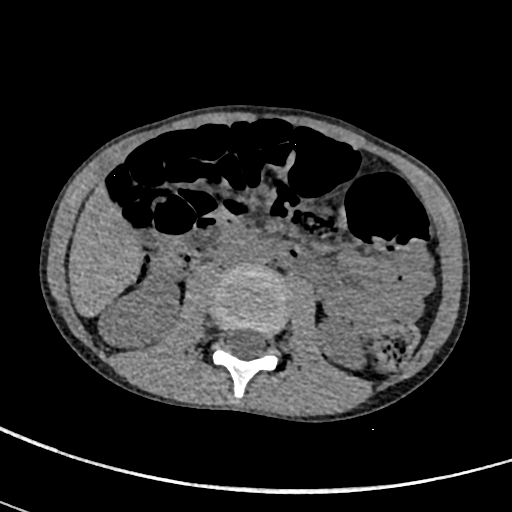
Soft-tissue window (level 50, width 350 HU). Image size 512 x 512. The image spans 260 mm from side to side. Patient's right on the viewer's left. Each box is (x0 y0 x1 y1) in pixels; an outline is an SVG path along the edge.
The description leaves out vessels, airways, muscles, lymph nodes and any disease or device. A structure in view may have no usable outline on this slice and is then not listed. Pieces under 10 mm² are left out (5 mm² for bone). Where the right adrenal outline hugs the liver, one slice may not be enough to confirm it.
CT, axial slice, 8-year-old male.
Structures:
- Liver: outline M99 184L139 246L141 261L133 279L97 313L85 319L76 310L70 294L69 254L78 218Z
- Right kidney: outline M162 283L174 284L179 291L177 315L168 331L158 341L144 347L121 348L106 343L97 328L101 313L111 303L130 292Z
- Small intestine: outline M262 115L301 122L347 140L361 151L363 164L359 171L331 195L311 201L287 183L280 182L266 196L263 211L292 230L329 242H351L370 256L429 250L435 261L436 284L424 299L425 309L417 320L360 337L345 322L323 310L316 290L306 279L255 260H235L224 264L209 261L186 241L198 222L199 214L176 191L165 193L154 201L148 233L136 235L130 230L112 204L102 180L128 150L150 136L173 128Z
- Large intestine: (133 235 198 287); (153 193 197 237); outline M377 169L399 170L423 200L433 227V241L428 246L402 253H369L352 240L324 238L297 229L266 210L274 189L285 184L317 209L341 217L342 198L350 183L361 173Z; (365 323 421 374)
- Spinal canal: (226 328 265 359)
- Left kidney: (317 317 366 370)
- Bones: outline M218 350L228 353L235 358L246 362L259 359L267 355L274 356L277 361L275 367L271 370H258L246 382L243 388L242 395L240 397H237L235 395L234 390V380L230 371L224 365L217 364L213 360V355Z
- Skin surface: outline M227 105L303 110L345 121L425 164L453 199L463 223L469 254V300L463 327L440 367L420 386L387 407L351 419L309 423L162 403L132 393L96 372L70 347L52 320L40 285V250L52 206L70 176L97 149L121 134L185 112Z